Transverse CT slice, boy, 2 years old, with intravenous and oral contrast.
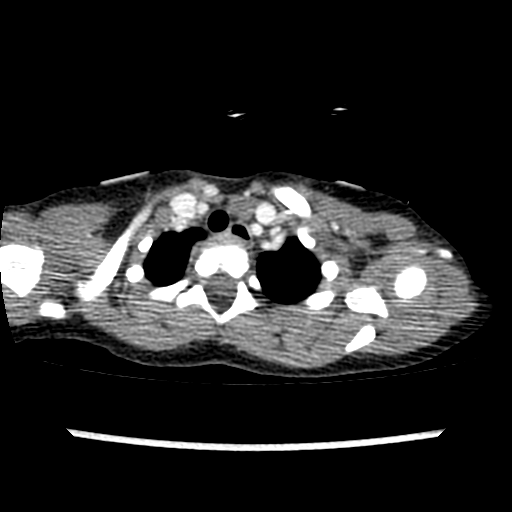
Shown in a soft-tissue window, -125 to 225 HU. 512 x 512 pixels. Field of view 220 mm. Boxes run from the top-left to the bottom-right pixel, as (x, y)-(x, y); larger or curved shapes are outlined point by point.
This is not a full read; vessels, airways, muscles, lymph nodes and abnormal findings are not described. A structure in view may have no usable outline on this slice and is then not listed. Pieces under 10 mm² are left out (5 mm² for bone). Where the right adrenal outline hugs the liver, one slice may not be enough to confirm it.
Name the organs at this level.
Vertebral canal, right lung, left lung, thymus and esophagus.
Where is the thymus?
At (230, 197)-(257, 220).
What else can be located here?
- Vertebral canal: outline (218, 273) (228, 275) (234, 283) (234, 297) (231, 302) (223, 306) (216, 305) (210, 299) (207, 290) (208, 280) (213, 275)
- Right lung: outline (192, 228) (198, 228) (205, 234) (192, 244) (181, 276) (168, 284) (159, 285) (154, 283) (147, 277) (144, 269) (144, 262) (154, 242) (164, 233) (180, 233)
- Left lung: outline (289, 239) (296, 240) (314, 259) (319, 270) (319, 277) (312, 290) (304, 297) (283, 302) (265, 292) (258, 277) (258, 259) (264, 253) (277, 252)
- Esophagus: (225, 220)-(253, 245)
- Bone: outline (10, 244) (39, 249) (43, 255) (39, 279) (23, 296) (18, 295) (2, 281) (0, 265) (1, 247); (40, 302)-(64, 317); outline (148, 202) (153, 202) (151, 213) (134, 234) (127, 240) (125, 250) (115, 275) (98, 295) (96, 295) (93, 299) (85, 300) (79, 292) (78, 284) (85, 284) (92, 279) (91, 277) (94, 275) (97, 267) (119, 238) (126, 232) (130, 224); (126, 264)-(143, 282); (138, 236)-(152, 252); (150, 280)-(187, 301); outline (239, 282) (243, 282) (251, 297) (257, 304) (252, 309) (238, 313) (226, 321) (217, 321) (207, 310) (199, 304) (191, 303) (181, 308) (177, 305) (176, 299) (180, 294) (187, 292) (195, 285) (200, 285) (205, 294) (208, 304) (212, 310) (220, 316) (232, 306) (237, 295) (237, 286); outline (226, 245) (236, 245) (246, 253) (248, 265) (247, 269) (239, 277) (232, 276) (220, 267) (207, 276) (200, 275) (195, 269) (195, 264) (200, 258) (203, 251) (205, 249) (216, 246); (250, 277)-(259, 288); outline (284, 187) (291, 188) (305, 199) (310, 211) (308, 216) (301, 216) (292, 212) (286, 205) (276, 197) (274, 190) (277, 188); (297, 228)-(315, 248); (307, 290)-(333, 310); (322, 261)-(338, 281); outline (362, 287) (373, 287) (375, 289) (383, 300) (387, 310) (387, 315) (385, 317) (376, 313) (355, 311) (348, 306) (345, 301) (347, 296) (346, 295) (349, 292); (345, 325)-(375, 351); outline (413, 266) (421, 269) (425, 274) (426, 281) (423, 289) (417, 295) (409, 298) (400, 297) (394, 289) (394, 284) (397, 276) (406, 268)
- Body surface (skin): outline (170, 169) (223, 176) (286, 171) (348, 182) (392, 196) (414, 210) (456, 249) (485, 292) (490, 303) (489, 315) (469, 337) (423, 363) (394, 370) (319, 378) (270, 377) (219, 366) (152, 367) (127, 361) (78, 341) (20, 336) (1, 306) (4, 302) (0, 282) (1, 214) (19, 204) (67, 188) (125, 174)